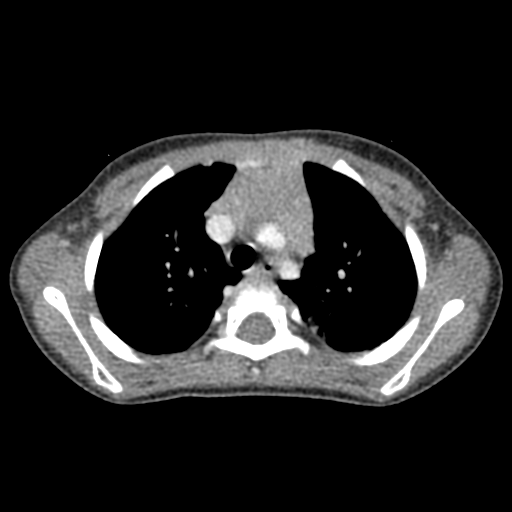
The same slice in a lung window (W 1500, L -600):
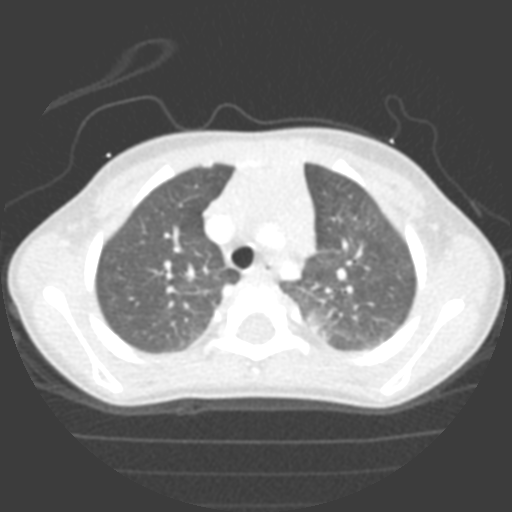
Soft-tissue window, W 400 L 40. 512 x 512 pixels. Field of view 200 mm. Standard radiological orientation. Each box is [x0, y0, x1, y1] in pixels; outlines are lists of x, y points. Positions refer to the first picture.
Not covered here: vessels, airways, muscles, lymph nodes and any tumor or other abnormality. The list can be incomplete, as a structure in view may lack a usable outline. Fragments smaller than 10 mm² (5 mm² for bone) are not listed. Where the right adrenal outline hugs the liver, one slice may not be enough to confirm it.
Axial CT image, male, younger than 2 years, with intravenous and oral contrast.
Structures:
[{"structure": "vertebral canal", "location": ["[236, 311, 275, 344]"]},
{"structure": "right lung", "location": ["outline 215,163 227,164 234,170 221,193 203,212 205,233 219,247 228,265 231,264 232,252 239,246 253,250 253,261 240,271 236,282 222,288 221,300 206,328 185,348 161,353 137,349 110,328 100,310 95,280 102,248 156,187 185,170 196,166 210,167"]},
{"structure": "left lung", "location": ["outline 306,163 323,166 362,187 401,235 409,250 416,280 413,303 407,317 393,333 371,347 343,349 333,345 323,331 303,317 297,303 286,292 286,284 301,276 306,259 316,252 314,209 304,177"]},
{"structure": "thymus", "location": ["outline 276,165 297,166 303,176 311,204 313,236 311,250 304,257 294,255 283,226 275,219 225,212 205,214 238,171"]},
{"structure": "esophagus", "location": ["[258, 257, 277, 275]"]},
{"structure": "bone", "location": ["outline 48,286 59,290 63,294 70,315 76,327 93,354 109,374 119,383 121,386 120,391 114,392 109,388 96,382 93,377 93,367 90,357 78,336 64,315 45,299 43,291", "[84, 233, 102, 289]", "outline 91,316 99,320 123,342 140,361 128,361 119,357 105,346 92,327 90,321", "outline 166,165 172,170 172,175 160,181 137,202 134,203 136,196 143,186", "outline 249,286 256,290 263,288 273,292 276,302 285,310 287,329 293,336 307,345 306,353 298,347 293,347 259,359 252,359 246,355 211,344 213,341 226,336 228,310 235,304 240,292 with a hole 254,311 264,312 271,319 276,330 275,335 269,341 260,345 245,342 234,335 241,321", "[334, 160, 357, 178]", "outline 414,318 418,318 418,322 413,333 404,345 393,355 381,362 374,364 360,364 355,361 362,358 366,354 373,351 389,340", "outline 453,299 460,299 463,302 462,309 457,314 442,324 434,333 425,349 412,365 409,371 410,374 407,382 401,388 389,394 383,393 381,391 382,387 397,374 412,358 434,328 443,306", "[406, 226, 426, 287]"]},
{"structure": "body surface (skin)", "location": ["outline 286,129 346,132 395,150 413,163 483,236 499,264 501,295 487,333 467,359 425,391 381,406 275,396 191,397 123,404 93,395 55,367 28,332 11,290 12,263 26,239 105,166 136,146 183,133"]}]